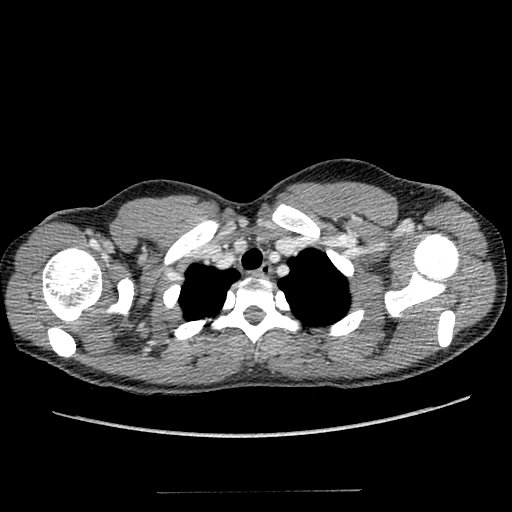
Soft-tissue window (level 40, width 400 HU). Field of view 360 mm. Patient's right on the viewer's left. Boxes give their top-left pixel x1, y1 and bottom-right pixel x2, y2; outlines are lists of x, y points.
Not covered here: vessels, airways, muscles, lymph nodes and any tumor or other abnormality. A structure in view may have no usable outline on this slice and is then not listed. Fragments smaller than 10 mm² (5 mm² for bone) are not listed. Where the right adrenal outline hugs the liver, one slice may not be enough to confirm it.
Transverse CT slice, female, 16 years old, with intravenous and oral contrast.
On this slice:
| Structure | Location |
|---|---|
| Spinal canal | x1=244 y1=306 x2=264 y2=323 |
| Right lung | x1=180 y1=265 x2=237 y2=319 |
| Left lung | outline [308, 249, 324, 254, 345, 281, 348, 295, 347, 308, 341, 317, 329, 323, 306, 323, 296, 316, 279, 285, 280, 280, 290, 273, 289, 261] |
| Esophagus | x1=256 y1=259 x2=271 y2=276 |
| Right breast | x1=116 y1=181 x2=198 y2=197 |
| Left breast | outline [335, 158, 350, 158, 372, 164, 398, 180, 408, 191, 405, 194, 398, 194, 357, 181, 312, 181, 301, 179, 295, 175, 296, 172, 309, 166] |
| Bones | outline [70, 248, 81, 250, 93, 258, 101, 273, 102, 288, 94, 303, 83, 309, 75, 319, 68, 321, 58, 317, 48, 307, 43, 298, 42, 280, 44, 269, 49, 261, 58, 253]; x1=48 y1=327 x2=75 y2=356; outline [126, 278, 130, 280, 133, 284, 134, 293, 131, 304, 126, 313, 110, 311, 110, 307, 115, 304, 119, 298, 118, 284, 120, 281]; x1=163 y1=285 x2=180 y2=307; outline [203, 221, 210, 221, 216, 224, 215, 231, 211, 237, 207, 241, 199, 245, 196, 245, 187, 253, 173, 261, 166, 259, 166, 254, 171, 246, 185, 233]; x1=175 y1=320 x2=204 y2=339; outline [240, 287, 244, 290, 268, 291, 274, 297, 278, 291, 282, 292, 288, 308, 285, 310, 280, 309, 275, 304, 274, 307, 280, 314, 294, 321, 298, 325, 297, 328, 289, 330, 274, 326, 267, 329, 253, 341, 239, 327, 225, 326, 218, 329, 212, 325, 217, 319, 226, 316, 233, 310, 234, 308, 232, 306, 225, 308, 224, 305, 228, 292, 231, 291, 235, 295] with a hole [251, 304, 257, 305, 266, 313, 264, 319, 257, 326, 250, 325, 242, 315, 244, 309]; outline [282, 204, 299, 210, 311, 219, 319, 228, 319, 235, 317, 237, 308, 236, 302, 233, 286, 229, 277, 224, 272, 219, 272, 214]; outline [329, 249, 332, 250, 338, 256, 350, 262, 354, 270, 351, 275, 346, 275, 333, 263, 326, 253, 326, 251]; outline [358, 310, 362, 311, 362, 318, 353, 330, 345, 335, 336, 336, 332, 334, 332, 328, 338, 322, 349, 314]; outline [412, 272, 416, 272, 425, 280, 442, 284, 444, 289, 439, 294, 427, 300, 404, 308, 400, 312, 400, 315, 393, 316, 386, 307, 385, 295, 390, 291, 399, 291, 407, 286, 411, 279]; x1=414 y1=234 x2=458 y2=279; x1=437 y1=310 x2=454 y2=346 |
| Skin surface | outline [340, 158, 361, 160, 400, 178, 448, 188, 497, 230, 509, 269, 507, 298, 491, 330, 456, 359, 409, 379, 357, 389, 258, 385, 193, 395, 143, 395, 81, 381, 28, 355, 17, 344, 1, 295, 1, 253, 51, 214, 70, 208, 96, 206, 147, 180, 184, 182, 233, 201, 246, 202, 304, 168] |